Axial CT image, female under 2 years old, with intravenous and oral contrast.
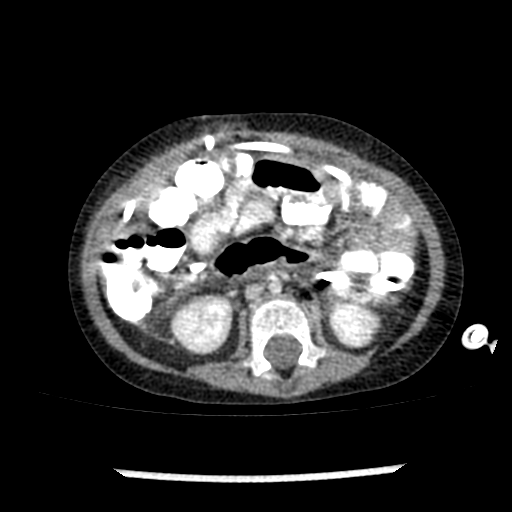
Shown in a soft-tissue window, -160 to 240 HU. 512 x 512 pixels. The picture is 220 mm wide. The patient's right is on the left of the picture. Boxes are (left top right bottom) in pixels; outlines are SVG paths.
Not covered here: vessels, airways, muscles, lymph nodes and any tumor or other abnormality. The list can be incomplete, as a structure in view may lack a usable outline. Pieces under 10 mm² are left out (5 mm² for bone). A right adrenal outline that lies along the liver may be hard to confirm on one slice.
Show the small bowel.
Outline M226 147L277 153H315L347 164L377 181L405 208L417 229L416 269L411 279L406 281L380 272L363 273L343 267L333 234L335 216L330 213L323 225L264 223L234 237L223 243L207 262V270L213 278L211 287L198 292H171L161 277L146 268L148 222L134 215L137 196L179 157Z.
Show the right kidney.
Outline M196 295L220 296L226 299L231 307L230 327L227 336L221 345L210 353H195L184 347L177 340L170 326L181 306Z.
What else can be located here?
- Large bowel: outline M115 220L146 222L143 266L162 280L167 288V296L162 300L154 297L149 311L134 323L122 319L112 310L98 276L100 245L110 223Z; outline M256 234L276 236L310 250H319L322 255L313 265L278 264L251 271L231 283L218 280L209 269V263L215 254L232 240L248 238Z; (325 282 387 305)
- Vertebral canal: (264 335 300 368)
- Left kidney: (328 303 379 347)
- Bone: outline M273 300L292 302L303 313L307 321L311 343L320 352L322 350L324 352L323 355H320L315 360V364L312 367L301 365L298 362L303 348L296 337L288 332H276L269 337L262 351L264 358L270 365L269 369L259 375L254 373L249 364L253 359L252 319L258 308Z
- Body surface (skin): outline M262 112L315 115L342 122L385 145L418 174L445 209L459 245L461 285L453 324L445 339L425 361L396 381L290 405L199 401L136 385L107 365L87 339L74 312L68 265L72 236L82 207L101 176L153 132L174 122L205 115Z